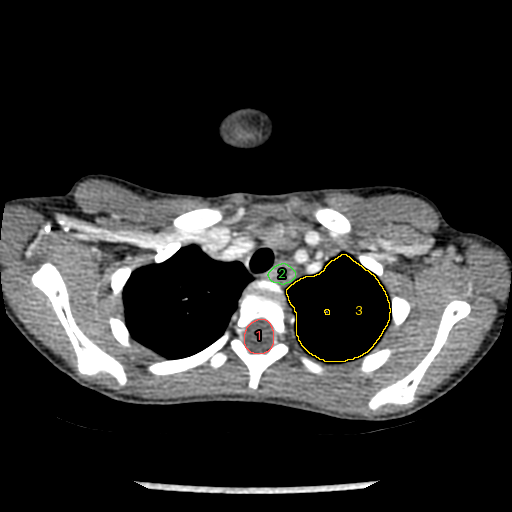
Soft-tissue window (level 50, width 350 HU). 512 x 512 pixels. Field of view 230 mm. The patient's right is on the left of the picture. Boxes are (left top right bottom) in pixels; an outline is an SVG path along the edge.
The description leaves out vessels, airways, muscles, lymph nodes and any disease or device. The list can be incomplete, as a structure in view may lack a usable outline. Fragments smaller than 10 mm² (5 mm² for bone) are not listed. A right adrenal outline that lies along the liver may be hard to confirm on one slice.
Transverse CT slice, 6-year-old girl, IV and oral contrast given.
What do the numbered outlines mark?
1: spinal canal
2: esophagus
3: left lung
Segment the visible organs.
Spinal canal: (244 319 273 353). The right lung is at outline M189 246L198 248L215 262H238L251 278L241 289L223 332L215 340L190 355L168 357L140 342L130 332L124 289L137 270L161 264Z. Left lung: outline M341 254L349 256L378 280L389 302V320L367 352L345 361H324L309 353L298 340L296 313L286 289L300 278L318 274Z. Esophagus at (267 263 295 284). Bones at outline M46 264L55 268L64 283L71 316L78 329L96 347L121 366L126 379L123 384L107 370L99 369L92 374H86L78 369V357L73 344L52 303L32 282V276Z; (110 319 127 345); (111 268 130 293); outline M225 335H227L225 342L215 352L216 354H222L225 357V359L222 364L217 367H214L211 364L212 357L210 356L203 362L180 372L169 374H157L151 370V367L157 363L169 360H179L197 354Z; (154 244 179 262); (175 209 217 228); outline M235 339L239 340L242 343L246 351L250 355H266L274 346L278 344H283L287 348V351L281 357L271 363L260 374L257 386L253 388L249 384L250 371L247 365L236 353L231 345V342Z; (238 296 284 332); (259 281 279 291); (305 361 316 371); (317 209 349 233); (360 256 382 275); (363 350 389 372); outline M453 301L465 302L469 305L470 311L451 327L444 344L434 356L417 384L412 400L407 403L385 402L373 409L371 408L369 403L378 393L406 377L429 353L434 345L443 313L447 306Z; (392 297 409 324). Skin surface at outline M93 175L113 176L157 190L196 195L283 193L360 186H396L412 190L432 202L453 225L483 236L510 253V303L495 340L476 366L441 397L397 419L354 421L249 402L148 405L119 401L78 383L54 366L24 337L1 303V211L18 199L55 194Z; (221 109 271 147).